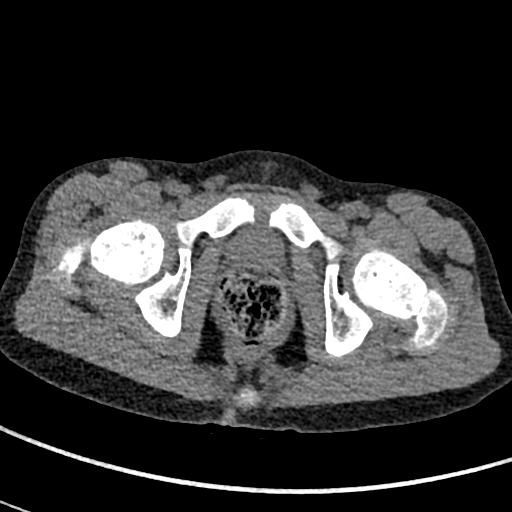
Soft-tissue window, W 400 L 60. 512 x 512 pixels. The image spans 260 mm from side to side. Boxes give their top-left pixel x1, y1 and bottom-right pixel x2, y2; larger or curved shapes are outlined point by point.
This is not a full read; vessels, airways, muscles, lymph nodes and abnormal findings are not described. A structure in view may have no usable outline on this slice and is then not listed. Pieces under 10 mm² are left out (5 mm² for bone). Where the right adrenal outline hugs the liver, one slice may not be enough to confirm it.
Axial CT, 8 y, male.
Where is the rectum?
Outline [242, 264, 258, 264, 278, 271, 286, 280, 291, 297, 291, 316, 284, 332, 264, 355, 248, 366, 238, 361, 215, 305, 220, 276, 228, 268].
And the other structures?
Right proximal femur: outline [131, 220, 151, 222, 163, 238, 163, 261, 158, 273, 152, 278, 137, 284, 116, 281, 91, 266, 88, 252, 84, 254, 73, 274, 64, 275, 56, 269, 60, 256, 69, 245, 93, 239, 104, 230]
Urinary bladder: x1=224 y1=227 x2=286 y2=257
Left proximal femur: outline [375, 251, 387, 252, 400, 259, 445, 301, 447, 321, 430, 346, 416, 349, 409, 344, 408, 341, 416, 330, 414, 315, 408, 319, 400, 319, 378, 311, 369, 306, 356, 291, 356, 265, 364, 255]
Other bones: outline [181, 247, 188, 248, 190, 251, 190, 277, 182, 306, 180, 329, 173, 336, 165, 336, 157, 331, 143, 316, 135, 297, 144, 289, 160, 281, 166, 273, 170, 275, 177, 273, 180, 264, 178, 250]; outline [228, 198, 244, 199, 252, 206, 253, 221, 244, 221, 228, 233, 218, 237, 212, 237, 206, 231, 202, 230, 195, 235, 190, 245, 181, 240, 176, 226, 178, 223, 193, 220]; outline [283, 203, 292, 203, 300, 206, 321, 233, 336, 244, 339, 250, 331, 259, 328, 257, 327, 248, 319, 239, 314, 240, 308, 246, 303, 248, 295, 244, 279, 227, 270, 225, 271, 213]; outline [330, 264, 338, 266, 336, 276, 338, 293, 343, 295, 347, 292, 349, 299, 368, 316, 372, 323, 361, 343, 351, 351, 340, 356, 329, 353, 325, 347, 326, 312, 323, 290, 326, 268]
Skin surface: outline [243, 150, 290, 154, 343, 179, 414, 188, 445, 198, 460, 207, 481, 232, 501, 288, 510, 301, 510, 385, 465, 410, 436, 419, 338, 433, 295, 433, 176, 423, 136, 415, 54, 387, 1, 358, 1, 279, 16, 254, 28, 211, 47, 184, 75, 166, 105, 158, 196, 162]